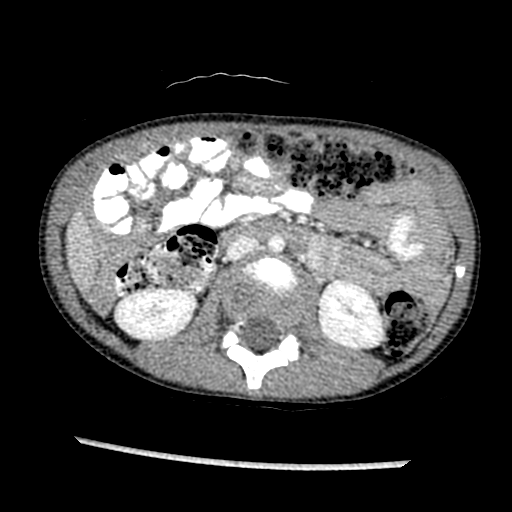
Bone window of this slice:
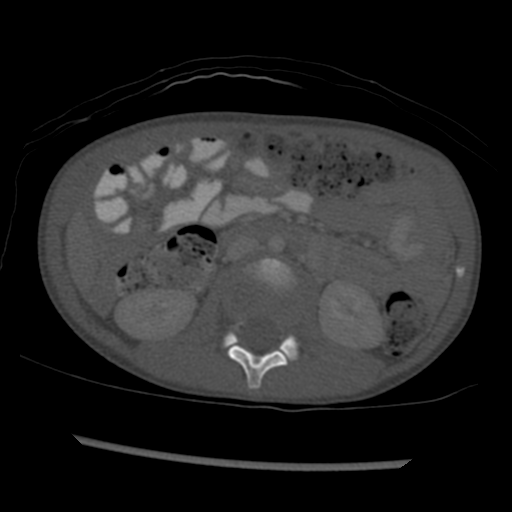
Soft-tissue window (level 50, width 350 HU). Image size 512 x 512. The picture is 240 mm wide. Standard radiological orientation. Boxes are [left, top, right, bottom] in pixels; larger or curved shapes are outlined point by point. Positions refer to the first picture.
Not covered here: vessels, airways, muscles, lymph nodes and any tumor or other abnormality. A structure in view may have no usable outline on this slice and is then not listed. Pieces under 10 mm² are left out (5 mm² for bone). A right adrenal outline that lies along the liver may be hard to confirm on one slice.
Axial CT image, boy aged 5.
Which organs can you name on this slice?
Liver, small bowel, large bowel, right kidney, duodenum and left kidney.
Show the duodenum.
Outline 257,220 273,222 304,233 307,235 305,247 301,249 279,234 263,231 240,234 234,237 229,243 223,242 221,238 221,231 224,228 231,225 240,224 246,221.
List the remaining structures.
- Liver: outline 78,207 85,216 93,239 95,258 93,279 97,300 101,308 100,313 85,299 77,288 68,268 66,232 70,217
- Small bowel: outline 196,135 231,139 293,186 323,200 348,198 380,184 411,177 423,180 437,197 453,237 454,259 450,271 429,290 417,293 395,286 377,295 353,281 320,281 305,264 309,235 297,227 262,218 238,220 219,228 200,221 182,223 156,234 116,266 103,265 97,258 96,243 82,204 84,190 93,175 105,163 124,154 163,141
- Large bowel: outline 186,225 208,226 221,239 225,264 204,290 194,293 178,287 149,286 125,293 115,302 101,297 97,286 98,266 115,269 155,238; outline 244,128 318,132 350,138 416,161 418,173 382,181 354,195 324,198 295,185 265,160 242,148 237,135; outline 441,285 445,285 442,305 435,321 425,335 405,355 397,358 384,356 382,353 384,323 378,301 395,290 400,289 413,294 422,294
- Right kidney: outline 154,288 178,289 192,294 195,302 191,319 184,329 169,337 148,339 131,335 115,322 116,305 130,294
- Left kidney: outline 333,281 357,285 372,298 383,327 382,338 376,345 367,347 342,345 331,339 322,330 317,316 318,302 324,288
- Bone: outline 230,331 237,337 237,344 255,356 262,356 276,350 285,338 292,335 298,344 297,358 289,360 287,365 274,367 268,370 263,375 259,387 249,388 244,369 228,356 228,349 223,346 224,337; [247, 258, 295, 290]; [456, 266, 464, 277]
- Body surface (skin): outline 199,112 311,116 361,122 403,134 441,153 456,169 467,189 480,233 475,297 464,324 451,342 414,375 372,397 343,403 287,404 202,396 168,389 123,369 84,341 56,308 40,268 39,223 51,184 76,153 108,134 156,118